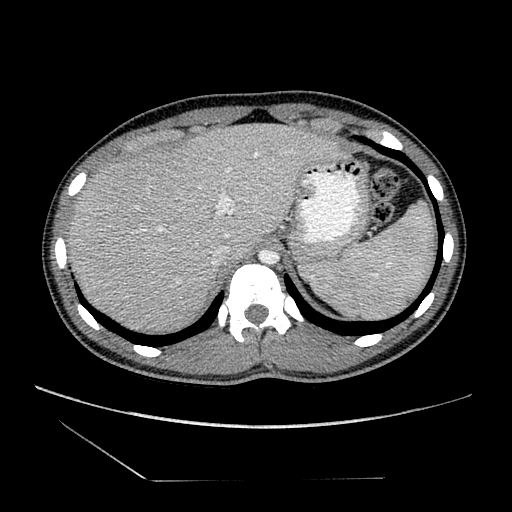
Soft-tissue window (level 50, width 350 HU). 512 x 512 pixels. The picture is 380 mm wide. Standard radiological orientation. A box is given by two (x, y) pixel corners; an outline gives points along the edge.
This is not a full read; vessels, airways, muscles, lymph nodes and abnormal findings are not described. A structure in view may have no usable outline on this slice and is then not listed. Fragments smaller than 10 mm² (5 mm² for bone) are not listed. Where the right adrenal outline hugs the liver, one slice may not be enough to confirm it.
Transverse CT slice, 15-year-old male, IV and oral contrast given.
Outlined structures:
- Liver: outline (258, 123) (282, 124) (321, 136) (340, 145) (350, 155) (311, 163) (301, 170) (290, 205) (279, 224) (250, 250) (219, 267) (198, 313) (186, 325) (169, 331) (141, 331) (123, 325) (95, 307) (76, 281) (67, 248) (70, 221) (89, 179) (107, 163) (126, 154) (163, 150) (214, 130)
- Right lung: outline (217, 296) (221, 296) (221, 302) (217, 308) (217, 312) (213, 320) (204, 329) (188, 337) (174, 341) (172, 343) (166, 343) (164, 345) (142, 345) (140, 343) (134, 343) (103, 325) (88, 310) (86, 306) (87, 305) (91, 307) (120, 327) (130, 332) (143, 334) (145, 336) (166, 336) (168, 334) (181, 332) (195, 324) (207, 312)
- Spinal canal: (244, 305)-(267, 322)
- Left lung: outline (287, 278) (291, 281) (303, 300) (314, 311) (326, 318) (338, 322) (383, 322) (385, 320) (395, 318) (416, 302) (417, 305) (404, 319) (382, 331) (365, 333) (362, 335) (344, 335) (317, 325) (308, 319) (302, 313) (296, 301) (289, 293) (285, 281); outline (376, 145) (382, 146) (384, 148) (389, 148) (391, 150) (396, 150) (402, 153) (412, 162) (415, 168) (414, 169) (409, 167) (404, 162) (395, 157) (391, 157) (385, 153) (380, 152) (375, 147)
- Stomach: outline (344, 158) (358, 160) (365, 170) (369, 194) (366, 228) (360, 239) (341, 253) (313, 261) (296, 260) (288, 248) (286, 234) (300, 175) (316, 164)
- Spleen: outline (419, 200) (426, 204) (431, 214) (433, 262) (420, 291) (399, 312) (382, 319) (343, 315) (314, 292) (300, 274) (302, 265) (337, 258) (381, 232)
- Large intestine: (368, 167)-(402, 234)
- Bones: (55, 238)-(66, 267); outline (81, 173) (85, 175) (85, 181) (76, 193) (70, 195) (68, 192) (69, 186) (72, 181); outline (79, 305) (82, 306) (92, 316) (98, 325) (98, 329) (93, 328) (82, 318) (77, 308); (134, 345)-(160, 357); outline (247, 264) (258, 264) (269, 268) (275, 274) (281, 292) (285, 297) (289, 296) (293, 300) (302, 319) (300, 321) (296, 319) (283, 307) (283, 313) (290, 325) (282, 334) (271, 325) (260, 327) (269, 311) (264, 305) (254, 302) (251, 302) (244, 310) (244, 315) (257, 328) (251, 326) (243, 328) (241, 331) (243, 341) (238, 341) (231, 333) (231, 316) (228, 311) (223, 325) (220, 324) (218, 313) (229, 297) (233, 275) (239, 268); (355, 334)-(381, 346); (381, 132)-(401, 149); outline (430, 293) (433, 294) (432, 302) (423, 313) (416, 317) (415, 313) (420, 304); outline (429, 176) (435, 178) (442, 189) (443, 196) (440, 200) (433, 194) (430, 188) (428, 183); (443, 234)-(453, 261)
- Skin surface: outline (280, 90) (323, 92) (366, 104) (405, 127) (441, 164) (457, 196) (465, 228) (461, 278) (442, 319) (422, 341) (396, 359) (359, 375) (324, 383) (262, 377) (220, 387) (184, 385) (134, 375) (94, 355) (78, 341) (60, 317) (50, 295) (42, 263) (46, 217) (67, 171) (106, 134) (147, 110) (194, 96)